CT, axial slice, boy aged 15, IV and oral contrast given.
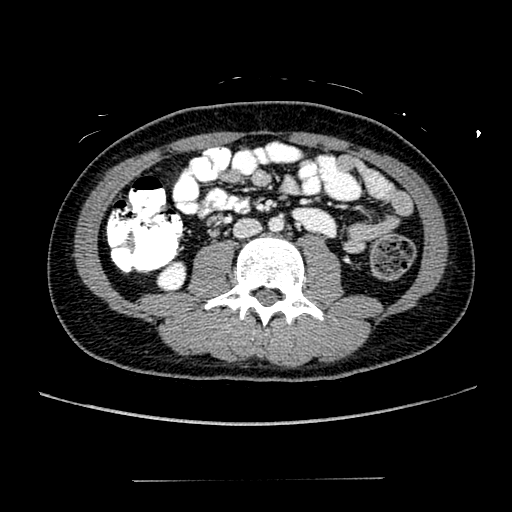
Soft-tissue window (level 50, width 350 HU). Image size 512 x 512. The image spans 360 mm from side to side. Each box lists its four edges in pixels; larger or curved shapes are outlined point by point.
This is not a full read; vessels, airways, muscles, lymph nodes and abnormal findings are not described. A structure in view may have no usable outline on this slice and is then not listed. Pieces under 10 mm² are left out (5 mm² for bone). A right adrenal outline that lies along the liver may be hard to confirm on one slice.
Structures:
Large bowel: outline (142, 175) (152, 175) (161, 182) (167, 207) (183, 222) (183, 234) (171, 257) (146, 272) (135, 274) (114, 262) (106, 238) (106, 225) (116, 199); outline (383, 235) (398, 235) (407, 238) (417, 249) (417, 256) (412, 266) (401, 278) (392, 284) (382, 283) (375, 279) (370, 268) (370, 251) (372, 244) (377, 238); area 36.3 cm². Right kidney at outline (175, 261) (181, 261) (185, 265) (185, 278) (182, 284) (176, 289) (162, 289) (159, 287) (157, 283) (158, 276) (168, 265); area 3.2 cm². Small bowel at outline (272, 140) (295, 146) (308, 158) (326, 152) (336, 155) (348, 153) (359, 158) (412, 197) (415, 204) (413, 213) (402, 217) (393, 231) (381, 233) (369, 241) (362, 252) (348, 253) (342, 242) (347, 236) (348, 226) (357, 221) (376, 224) (385, 219) (394, 206) (367, 195) (363, 186) (361, 196) (353, 201) (333, 199) (323, 192) (318, 195) (281, 193) (278, 190) (280, 180) (285, 174) (296, 172) (294, 163) (265, 165) (263, 169) (271, 177) (267, 186) (251, 185) (246, 178) (238, 183) (217, 180) (200, 187) (201, 198) (214, 186) (223, 187) (232, 196) (249, 196) (251, 207) (248, 213) (218, 211) (200, 218) (185, 214) (173, 202) (174, 183) (193, 156) (211, 147) (227, 146) (237, 151) (264, 146); outline (306, 206) (320, 208) (327, 212) (333, 218) (336, 224) (336, 236) (334, 238) (306, 230) (296, 219) (290, 215) (292, 209); area 60.7 cm². Bone at outline (258, 238) (282, 239) (297, 250) (303, 265) (301, 293) (321, 312) (320, 319) (309, 313) (302, 313) (288, 322) (280, 310) (263, 323) (253, 307) (249, 307) (242, 317) (238, 307) (234, 309) (220, 304) (206, 308) (210, 300) (238, 285) (238, 257) (247, 244) with a hole (254, 287) (277, 287) (286, 298) (269, 306) (261, 304) (249, 293). The body surface (skin) is at outline (262, 100) (313, 102) (366, 116) (397, 132) (438, 169) (459, 201) (473, 246) (473, 289) (462, 317) (443, 339) (423, 353) (392, 365) (326, 381) (277, 383) (175, 379) (135, 373) (87, 355) (60, 323) (48, 289) (48, 247) (52, 229) (76, 179) (109, 145) (152, 120) (194, 106).